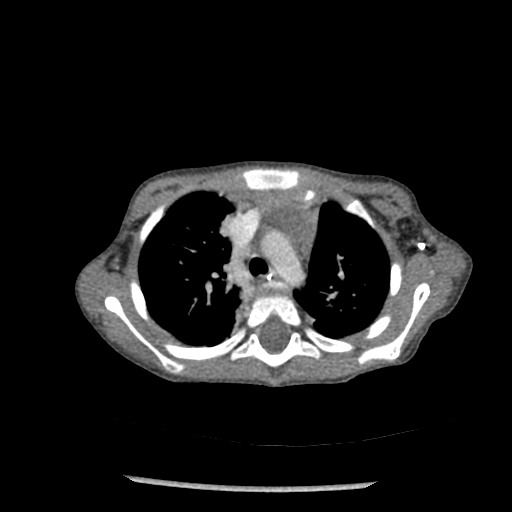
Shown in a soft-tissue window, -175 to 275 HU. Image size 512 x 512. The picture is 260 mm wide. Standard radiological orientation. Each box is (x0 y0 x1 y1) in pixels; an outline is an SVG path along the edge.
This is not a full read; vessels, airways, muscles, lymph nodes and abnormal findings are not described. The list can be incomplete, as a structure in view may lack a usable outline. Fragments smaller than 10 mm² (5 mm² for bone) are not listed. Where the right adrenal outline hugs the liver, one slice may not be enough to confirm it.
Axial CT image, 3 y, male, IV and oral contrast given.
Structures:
| Structure | Location |
|---|---|
| Right lung | outline M200 190L214 191L234 206V210L221 222L219 232L231 242V255L223 266L226 286L229 289L233 286L239 288L240 299L231 333L210 346L183 343L152 319L137 271L140 249L167 209L180 197Z |
| Spinal canal | (260 319 289 351) |
| Esophagus | (266 271 278 281) |
| Left lung | outline M329 201L364 220L378 235L389 258V289L379 312L366 327L342 337H328L317 331L315 318L300 306L293 295L306 283L320 207Z with a hole M336 254L343 256L340 261L344 271L342 280L337 276Z |
| Bones | outline M108 296H113L117 299L124 315L136 331L149 344L166 358L182 366V368L177 373L169 371L162 363L159 357L130 329L128 325L115 312L109 310L106 307L105 299Z; (131 284 146 318); (140 208 162 240); outline M241 331H243L242 337L228 351L225 353L216 354L207 359L198 360L181 358L174 355L168 349L169 345L188 348H210L223 343Z; outline M294 333L299 335V340L301 342H307L314 346L318 351L319 355L316 357L313 355L295 354L277 365H270L253 355L237 357L234 359L231 358L232 353L246 343L250 339V336L252 334H255L257 336L259 344L269 354H278L286 348L291 336Z; (244 170 297 189); (248 297 299 326); (306 192 312 199); outline M307 330H311L325 338L345 342L350 347L345 351H326L320 348L308 336Z; outline M355 200L360 204L372 221V225L359 214L347 209V207Z; outline M423 283L427 284L429 287V294L421 305L407 333L403 338L399 347L398 355L393 359L373 357L360 363L358 360L365 352L391 343L402 333L410 319L413 310L414 292L416 288Z; (368 317 388 338); (391 265 401 294) |
| Skin surface | outline M249 160L300 162L391 178L405 186L429 221L465 251L470 261V272L463 292L452 309L430 328L408 359L337 383L262 386L178 382L160 377L130 361L111 347L89 323L76 296L78 277L113 239L136 190L151 177L169 170Z |